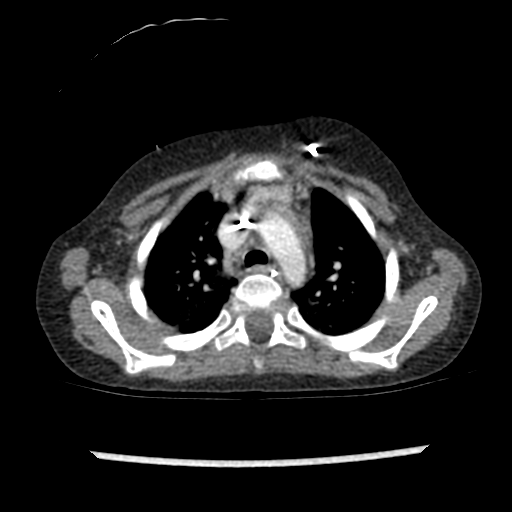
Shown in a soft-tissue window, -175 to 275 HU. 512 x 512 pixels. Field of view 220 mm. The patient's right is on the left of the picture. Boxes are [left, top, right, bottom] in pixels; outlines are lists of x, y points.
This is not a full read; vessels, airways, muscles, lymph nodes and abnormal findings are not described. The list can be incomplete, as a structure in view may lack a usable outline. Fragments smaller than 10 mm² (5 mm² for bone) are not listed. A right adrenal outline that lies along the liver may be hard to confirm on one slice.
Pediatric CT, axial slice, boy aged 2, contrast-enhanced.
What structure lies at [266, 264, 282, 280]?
Esophagus.
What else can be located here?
- Right lung: outline 204,193 224,208 209,229 220,251 217,255 207,254 198,263 191,273 190,285 198,286 205,293 224,287 227,297 210,321 193,331 184,331 179,323 161,318 150,305 146,294 146,271 160,236 198,195
- Thymus: [245, 182, 292, 205]
- Spinal canal: [246, 311, 272, 337]
- Left lung: outline 317,190 332,196 354,216 376,249 383,266 383,290 379,301 364,321 345,330 333,331 334,323 322,314 324,289 328,286 332,292 338,290 343,264 330,255 324,261 317,257 312,223 312,197
- Skeleton: outline 95,300 102,301 109,306 119,333 131,347 154,356 173,355 175,357 173,363 171,365 151,366 132,373 129,372 126,369 127,361 121,346 109,334 91,310 91,303; [129, 279, 147, 319]; [137, 222, 162, 263]; outline 223,310 225,310 230,316 229,323 199,347 192,350 173,349 163,341 167,337 192,334 205,329 219,317; outline 240,316 243,317 244,329 248,337 247,344 237,341 223,349 218,349 215,344 216,338 218,338 229,330 235,324 236,320; [235, 274, 281, 307]; [239, 161, 279, 178]; [253, 356, 266, 372]; outline 277,313 281,315 283,318 284,325 291,332 303,337 305,345 301,349 281,342 269,345 272,333 274,331 274,316; outline 293,307 297,309 297,312 305,323 315,332 321,335 321,337 309,333 300,327 293,325 288,320 288,312; outline 428,296 434,296 437,303 400,348 395,357 396,365 394,367 389,368 373,362 353,361 347,351 336,349 329,344 326,337 350,334 385,318 384,323 375,336 358,349 361,352 367,353 387,350 398,343 406,334 419,304; outline 348,196 355,198 364,208 373,224 375,233 374,235 372,235 369,232 353,210 348,202; [386, 251, 398, 301]
- Outer skin contour: outline 310,116 346,122 368,136 394,164 422,209 473,260 480,281 479,310 472,331 456,357 431,375 398,385 289,393 139,391 94,383 70,370 51,346 36,308 39,273 55,240 84,217 130,166 165,144 213,130